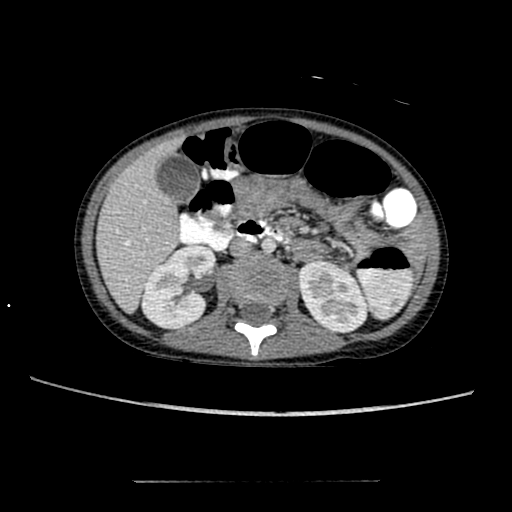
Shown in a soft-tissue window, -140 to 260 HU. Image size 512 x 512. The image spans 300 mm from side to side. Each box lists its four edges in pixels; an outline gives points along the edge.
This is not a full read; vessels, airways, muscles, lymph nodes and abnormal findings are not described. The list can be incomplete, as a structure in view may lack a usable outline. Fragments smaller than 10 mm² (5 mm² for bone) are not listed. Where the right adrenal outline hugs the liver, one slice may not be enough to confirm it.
Transverse CT slice, boy aged 7, IV contrast given.
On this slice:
Vertebral canal: left=242, top=303, right=271, bottom=325
Liver: outline (181, 135) (185, 137) (178, 147) (158, 159) (152, 171) (155, 189) (175, 205) (179, 241) (148, 273) (136, 309) (126, 313) (110, 293) (98, 261) (96, 232) (100, 210) (113, 183) (130, 164) (156, 146)
Gallbladder: left=155, top=154, right=200, bottom=202
Duodenum: left=235, top=218, right=293, bottom=244
Small bowel: outline (245, 174) (276, 180) (299, 177) (320, 195) (336, 203) (368, 200) (393, 186) (407, 188) (423, 222) (423, 272) (421, 275) (417, 273) (408, 253) (394, 242) (374, 244) (356, 256) (350, 244) (326, 220) (305, 207) (288, 207) (268, 215) (236, 217) (237, 192) (233, 180); left=285, top=237, right=332, bottom=262
Large bowel: outline (275, 119) (295, 122) (325, 136) (349, 140) (375, 151) (393, 171) (390, 185) (371, 197) (347, 201) (323, 194) (301, 175) (275, 178) (244, 172) (231, 181) (235, 193) (232, 213) (234, 235) (227, 247) (216, 251) (205, 244) (182, 243) (179, 209) (194, 199) (202, 185) (200, 170) (181, 150) (185, 139) (205, 130); outline (387, 244) (399, 247) (406, 255) (411, 264) (413, 279) (411, 289) (401, 309) (388, 319) (377, 320) (371, 315) (368, 308) (366, 296) (356, 274) (356, 265) (366, 252) (374, 247)
Right kidney: outline (188, 246) (209, 248) (215, 256) (215, 262) (206, 276) (188, 279) (182, 285) (186, 291) (196, 292) (204, 299) (205, 309) (196, 320) (187, 325) (173, 329) (165, 328) (146, 317) (142, 310) (141, 299) (151, 274) (175, 252)
Left kidney: outline (315, 261) (334, 264) (349, 273) (357, 282) (367, 315) (355, 329) (348, 332) (328, 329) (317, 322) (308, 310) (300, 289) (299, 272) (303, 266)
Bone: outline (238, 322) (242, 322) (256, 328) (263, 325) (271, 324) (275, 327) (276, 331) (273, 334) (265, 336) (261, 340) (258, 346) (257, 353) (254, 355) (251, 352) (251, 346) (247, 337) (243, 333) (237, 331) (235, 328) (235, 325)
Body surface (skin): outline (247, 107) (317, 112) (350, 122) (395, 149) (428, 186) (447, 235) (447, 274) (430, 318) (403, 347) (372, 359) (345, 359) (309, 367) (192, 363) (154, 357) (128, 346) (114, 336) (92, 310) (76, 268) (74, 231) (80, 204) (97, 173) (123, 147) (156, 128) (204, 112)